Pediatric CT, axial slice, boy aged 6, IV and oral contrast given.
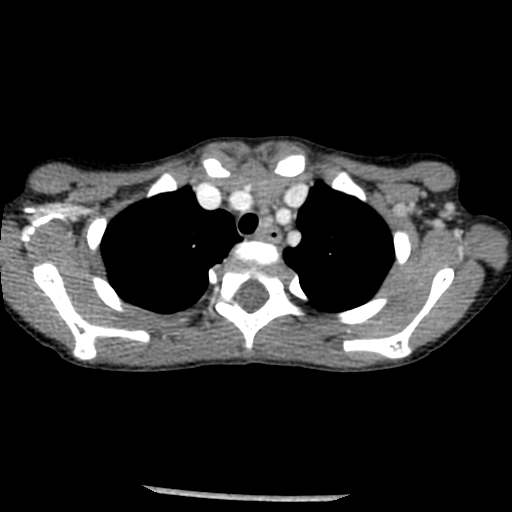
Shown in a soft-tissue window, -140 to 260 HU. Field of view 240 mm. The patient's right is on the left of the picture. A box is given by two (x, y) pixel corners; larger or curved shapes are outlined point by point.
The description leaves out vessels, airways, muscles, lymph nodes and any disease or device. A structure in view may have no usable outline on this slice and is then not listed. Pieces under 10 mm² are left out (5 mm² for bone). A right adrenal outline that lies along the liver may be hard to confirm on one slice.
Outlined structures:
Spinal canal: outline (252, 279) (260, 281) (266, 292) (265, 302) (262, 308) (256, 313) (243, 310) (237, 301) (237, 292) (241, 285) (245, 281)
Right lung: outline (185, 186) (191, 189) (204, 210) (228, 212) (240, 239) (220, 262) (207, 270) (207, 285) (194, 303) (170, 313) (159, 313) (131, 303) (117, 293) (110, 283) (102, 257) (102, 239) (110, 222) (131, 205)
Left lung: outline (316, 182) (368, 205) (386, 224) (393, 243) (393, 261) (373, 295) (360, 305) (342, 311) (324, 311) (311, 305) (298, 274) (284, 260) (285, 249) (295, 247) (302, 239) (296, 220)
Thymus: (238, 157)-(264, 178)
Esophagus: (252, 226)-(282, 243)
Bones: outline (44, 263) (50, 263) (56, 268) (71, 305) (83, 320) (90, 325) (100, 327) (128, 331) (141, 330) (148, 335) (147, 341) (122, 336) (96, 336) (93, 342) (95, 349) (93, 357) (83, 359) (75, 355) (76, 340) (72, 331) (59, 314) (51, 299) (34, 279) (33, 269); (87, 218)-(106, 249); outline (94, 278) (99, 278) (105, 281) (111, 287) (120, 302) (120, 310) (112, 308) (105, 303) (99, 296) (94, 286); (148, 174)-(176, 195); (203, 158)-(229, 176); (209, 270)-(216, 282); outline (252, 269) (254, 269) (254, 272) (267, 277) (276, 277) (283, 286) (283, 292) (287, 300) (299, 313) (287, 313) (273, 318) (254, 334) (251, 346) (247, 347) (244, 334) (232, 321) (217, 311) (216, 304) (224, 300) (221, 295) (221, 289) (223, 277) (227, 272) (243, 273) with a hole (250, 277) (260, 281) (270, 295) (265, 304) (251, 314) (244, 311) (236, 303) (232, 305) (229, 303) (239, 285); outline (244, 242) (260, 242) (262, 244) (270, 244) (274, 246) (277, 252) (277, 259) (270, 263) (261, 264) (255, 260) (244, 260) (238, 257) (236, 250) (238, 246); outline (292, 155) (303, 156) (303, 170) (294, 176) (283, 176) (276, 173) (275, 170) (278, 163) (281, 160); (289, 276)-(305, 298); (332, 172)-(365, 199); outline (381, 298) (385, 300) (385, 303) (377, 312) (366, 320) (354, 324) (342, 321) (340, 316) (342, 313) (362, 306) (373, 300); outline (444, 268) (450, 268) (453, 271) (453, 279) (413, 329) (407, 342) (410, 351) (406, 355) (401, 357) (388, 357) (374, 351) (346, 351) (344, 349) (343, 345) (345, 341) (379, 339) (401, 332) (423, 308) (430, 294) (431, 285) (435, 275); (394, 232)-(410, 263)
Skin surface: outline (269, 135) (304, 138) (363, 154) (422, 152) (443, 157) (457, 171) (465, 203) (474, 211) (510, 226) (510, 283) (460, 331) (428, 355) (406, 365) (366, 372) (330, 372) (263, 364) (213, 365) (159, 372) (93, 369) (71, 363) (38, 342) (16, 323) (1, 302) (1, 212) (30, 172) (42, 162) (61, 157) (144, 161) (173, 154) (211, 138)